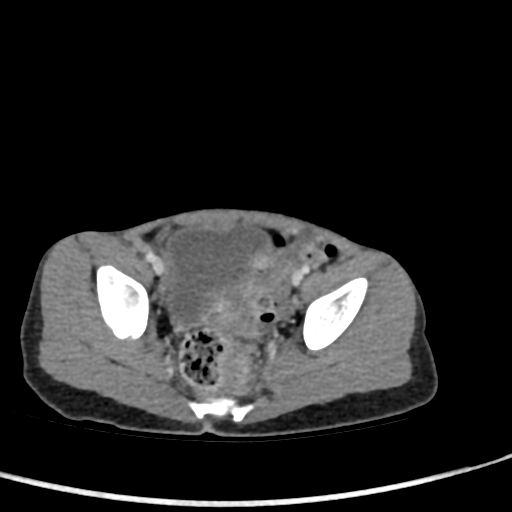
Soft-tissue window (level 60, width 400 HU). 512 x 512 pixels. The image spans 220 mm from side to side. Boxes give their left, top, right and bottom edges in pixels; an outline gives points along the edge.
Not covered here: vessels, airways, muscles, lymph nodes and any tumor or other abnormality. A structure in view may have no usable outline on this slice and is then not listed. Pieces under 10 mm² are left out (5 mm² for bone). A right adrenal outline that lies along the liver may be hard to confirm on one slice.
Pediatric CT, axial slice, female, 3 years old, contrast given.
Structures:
| Organ or tissue | Where |
|---|---|
| Urinary bladder | outline (232, 224) (265, 232) (270, 240) (267, 252) (252, 266) (244, 281) (225, 289) (214, 300) (199, 322) (191, 325) (179, 323) (170, 314) (167, 303) (171, 282) (168, 238) (175, 231) (187, 227) |
| Rectum | outline (202, 328) (228, 332) (249, 349) (255, 363) (255, 377) (252, 386) (246, 392) (238, 395) (203, 393) (195, 390) (184, 379) (178, 363) (180, 345) (189, 333) |
| Uterus and cervix | outline (236, 287) (242, 290) (242, 305) (238, 326) (234, 330) (229, 331) (226, 329) (203, 324) (202, 322) (217, 299) (226, 291) |
| Large intestine | outline (261, 291) (273, 294) (277, 298) (279, 306) (277, 319) (274, 322) (265, 325) (261, 325) (255, 322) (250, 309) (251, 298); outline (275, 230) (281, 232) (285, 236) (287, 245) (275, 258) (265, 273) (262, 275) (258, 275) (254, 272) (254, 267) (269, 252) (272, 244) (270, 233); outline (317, 236) (322, 236) (334, 244) (337, 247) (337, 254) (332, 259) (326, 261) (306, 262) (301, 258) (299, 251) (308, 240) |
| Skeleton | outline (108, 265) (135, 280) (146, 292) (148, 299) (147, 322) (145, 329) (137, 338) (131, 336) (119, 338) (102, 315) (97, 291) (97, 271) (102, 266); outline (222, 399) (231, 400) (233, 402) (233, 405) (238, 408) (247, 406) (251, 406) (251, 408) (245, 413) (240, 420) (236, 421) (233, 418) (234, 417) (231, 412) (231, 407) (229, 407) (221, 415) (209, 412) (205, 413) (200, 418) (196, 415) (190, 406) (191, 403) (210, 404) (213, 401); outline (360, 277) (366, 280) (367, 286) (362, 302) (353, 319) (331, 343) (316, 350) (310, 349) (306, 345) (303, 336) (303, 326) (309, 306) (322, 296) |
| Outer skin contour | outline (202, 208) (248, 208) (287, 214) (318, 224) (395, 259) (413, 281) (423, 305) (436, 369) (436, 385) (430, 398) (415, 409) (385, 419) (271, 439) (140, 433) (70, 419) (48, 407) (25, 377) (20, 341) (28, 297) (45, 253) (61, 239) (79, 232) (124, 228) |